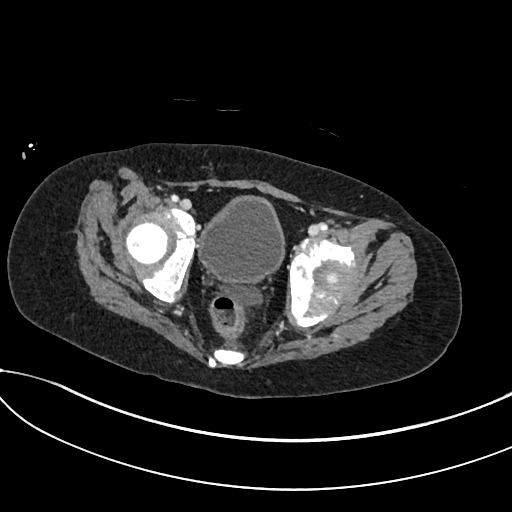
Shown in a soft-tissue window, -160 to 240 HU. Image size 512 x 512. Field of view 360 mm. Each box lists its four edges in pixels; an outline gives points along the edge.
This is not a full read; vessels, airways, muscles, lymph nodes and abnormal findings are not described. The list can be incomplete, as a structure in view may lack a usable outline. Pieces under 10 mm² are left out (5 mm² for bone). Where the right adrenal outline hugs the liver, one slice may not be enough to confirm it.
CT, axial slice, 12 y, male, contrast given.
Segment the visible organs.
| Structure | Location |
|---|---|
| Bladder | outline (246, 195) (261, 196) (273, 207) (283, 233) (284, 255) (278, 268) (260, 282) (227, 283) (202, 264) (198, 254) (199, 242) (207, 224) (234, 198) |
| Rectum | outline (217, 296) (226, 296) (243, 307) (244, 328) (241, 334) (235, 338) (227, 339) (222, 337) (218, 334) (213, 326) (210, 315) (210, 305) (212, 300) |
| Head of the right femur | outline (145, 222) (152, 222) (159, 225) (167, 235) (165, 253) (160, 260) (153, 263) (143, 263) (138, 261) (130, 254) (127, 247) (127, 236) (129, 232) (135, 226) |
| Head of the left femur | left=326, top=271, right=339, bottom=284 |
| Remaining bones | outline (174, 209) (181, 210) (188, 214) (193, 220) (194, 232) (191, 237) (194, 242) (194, 247) (179, 288) (174, 292) (171, 301) (165, 301) (149, 291) (145, 287) (144, 281) (151, 278) (160, 270) (176, 249) (176, 243) (179, 238) (178, 232) (180, 232) (182, 228) (172, 213); outline (218, 350) (228, 350) (232, 352) (237, 352) (242, 356) (242, 358) (240, 361) (235, 363) (225, 363) (216, 357) (215, 353); outline (324, 240) (348, 247) (353, 254) (353, 258) (349, 264) (336, 259) (326, 259) (312, 270) (311, 277) (313, 283) (304, 315) (307, 318) (321, 315) (324, 317) (312, 325) (302, 326) (292, 313) (290, 267) (298, 255) (308, 255) (314, 246) |
| Body surface (skin) | outline (154, 142) (227, 144) (264, 150) (345, 174) (391, 197) (443, 243) (457, 270) (461, 316) (445, 351) (422, 371) (386, 385) (334, 395) (244, 400) (222, 397) (131, 371) (92, 355) (32, 323) (14, 301) (7, 266) (12, 232) (31, 194) (53, 171) (79, 157) |